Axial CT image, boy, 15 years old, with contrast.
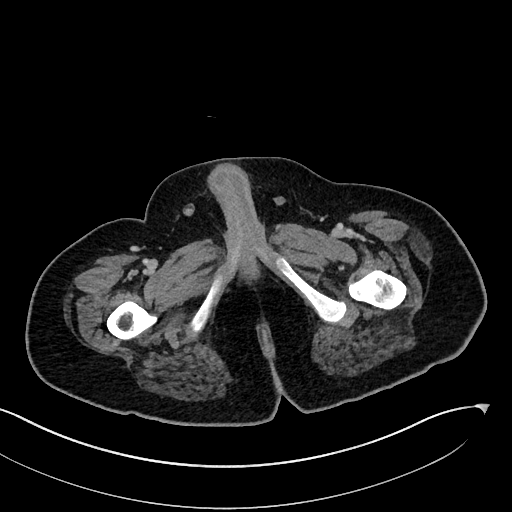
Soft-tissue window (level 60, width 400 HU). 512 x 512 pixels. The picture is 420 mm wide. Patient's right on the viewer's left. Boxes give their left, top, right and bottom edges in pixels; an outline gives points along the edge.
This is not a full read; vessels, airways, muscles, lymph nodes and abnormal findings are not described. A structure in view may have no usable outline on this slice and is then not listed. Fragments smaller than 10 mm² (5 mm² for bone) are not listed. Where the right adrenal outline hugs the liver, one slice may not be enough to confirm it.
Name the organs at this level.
Right proximal femur and left proximal femur.
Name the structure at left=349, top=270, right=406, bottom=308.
Left proximal femur.
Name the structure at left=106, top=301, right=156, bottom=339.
Right proximal femur.
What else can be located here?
Other bones: outline (212, 287) (216, 289) (211, 297) (205, 318) (200, 327) (196, 330) (194, 329) (192, 322); outline (279, 258) (284, 258) (294, 272) (316, 291) (332, 300) (342, 302) (345, 305) (346, 309) (344, 314) (336, 321) (329, 321) (324, 319) (306, 295) (285, 274) (278, 269) (276, 266) (276, 261)
Outer skin contour: outline (245, 156) (285, 158) (331, 181) (389, 188) (434, 208) (464, 243) (485, 288) (485, 312) (465, 348) (455, 357) (416, 377) (361, 399) (313, 412) (301, 411) (284, 401) (269, 420) (244, 427) (173, 425) (124, 415) (67, 395) (45, 383) (28, 357) (26, 320) (32, 293) (46, 267) (68, 246) (98, 226) (140, 216) (155, 189) (171, 174) (211, 160)